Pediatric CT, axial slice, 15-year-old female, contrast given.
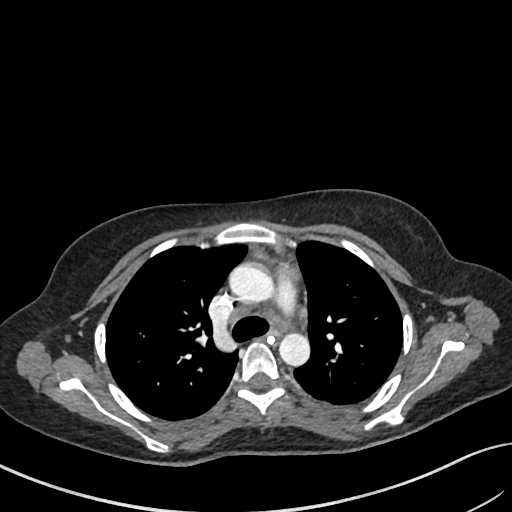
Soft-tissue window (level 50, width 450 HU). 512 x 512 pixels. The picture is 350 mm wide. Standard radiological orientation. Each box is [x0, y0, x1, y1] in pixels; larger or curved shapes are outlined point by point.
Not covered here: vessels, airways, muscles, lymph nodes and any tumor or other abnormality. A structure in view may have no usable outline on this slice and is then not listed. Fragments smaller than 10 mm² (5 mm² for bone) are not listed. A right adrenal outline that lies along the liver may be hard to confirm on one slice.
Structures:
Vertebral canal at outline 259,372 266,374 270,378 272,385 267,390 255,392 250,388 249,380 254,374. Right lung: outline 228,244 243,244 247,251 211,299 207,312 215,345 224,352 237,352 238,360 231,380 215,404 196,417 173,421 151,415 125,394 109,369 106,324 110,312 133,275 153,256 179,245 203,249; outline 247,316 257,316 262,318 265,321 265,332 262,335 254,337 250,340 238,343 232,337 232,329 240,319; area 84.8 cm². Left lung: outline 306,240 341,247 373,268 387,285 401,312 402,346 397,362 381,386 357,403 334,405 316,399 294,377 294,370 310,355 307,296 295,253 298,244; area 62.3 cm². Thymus: outline 251,244 256,244 263,247 273,257 277,264 275,270 272,270 263,261 258,259 249,258 242,261 249,253 249,245; area 2.0 cm². The esophagus is at outline 274,329 278,330 281,333 282,337 276,346 271,347 267,345 263,339 271,330; area 1.2 cm². The bone is at outline 74,377 76,377 81,382 87,392 108,413 129,424 134,425 145,436 167,446 167,449 163,451 150,449 147,446 145,439 138,433 136,433 127,425 101,412 84,391 77,388 63,390 59,386 61,381 65,381; outline 100,324 103,324 105,332 103,361 100,359 95,346 95,333; outline 110,384 119,389 132,405 149,420 146,421 140,419 128,413 115,400 109,388; [151, 240, 175, 255]; outline 239,224 253,224 265,227 275,234 275,240 273,242 256,240 240,240 223,243 218,242 217,237 220,233 228,228; outline 280,387 284,392 269,404 265,409 264,413 262,413 259,408 249,400 238,395 238,392 241,389 245,389 257,395 262,395 271,391 274,388; outline 254,343 263,344 270,351 275,361 278,376 276,378 271,378 265,372 258,370 246,381 242,379 243,356 248,348; outline 344,240 358,247 371,260 372,265 347,249 342,244; outline 397,375 399,375 400,380 395,391 390,396 389,399 379,407 370,411 365,411 364,409 373,401 382,387 389,380; outline 447,340 456,342 460,341 464,344 464,347 461,350 447,351 442,356 439,360 439,363 434,374 404,402 400,410 400,415 403,419 396,424 392,424 388,421 382,420 366,429 365,426 368,423 396,407 409,392 425,380 438,361 443,343; outline 406,315 410,318 412,324 412,341 409,349 405,353 403,321. Body surface (skin): outline 334,188 377,192 409,204 432,224 454,256 510,278 510,389 478,401 415,433 359,451 321,455 229,455 184,467 137,463 83,449 35,431 1,411 0,323 38,297 61,255 81,235 114,217 151,206 247,202.